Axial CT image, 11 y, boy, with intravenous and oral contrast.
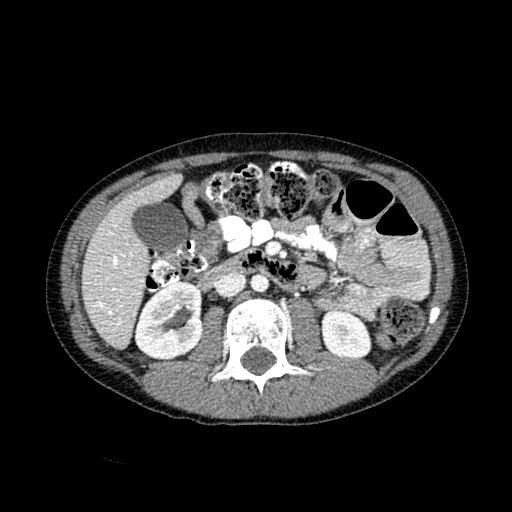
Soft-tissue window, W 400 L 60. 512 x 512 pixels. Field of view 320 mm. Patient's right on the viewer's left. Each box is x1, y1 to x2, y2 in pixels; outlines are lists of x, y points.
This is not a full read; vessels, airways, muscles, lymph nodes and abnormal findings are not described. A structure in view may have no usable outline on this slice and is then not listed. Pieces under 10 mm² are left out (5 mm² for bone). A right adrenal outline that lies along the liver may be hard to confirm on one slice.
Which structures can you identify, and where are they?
[{"structure": "spinal canal", "location": ["x1=243 y1=348 x2=273 y2=373"]},
{"structure": "liver", "location": ["outline [171, 174, 181, 175, 174, 190, 163, 199, 139, 206, 131, 215, 133, 233, 147, 252, 147, 272, 129, 341, 126, 346, 116, 348, 99, 333, 84, 304, 82, 272, 86, 251, 99, 224, 119, 201]"]},
{"structure": "gallbladder", "location": ["x1=132 y1=202 x2=187 y2=250"]},
{"structure": "duodenum", "location": ["outline [251, 249, 263, 250, 269, 258, 287, 260, 294, 263, 298, 273, 296, 288, 294, 290, 283, 291, 266, 274, 247, 271, 229, 271, 220, 276, 206, 291, 202, 291, 199, 288, 198, 281, 203, 275, 236, 254]"]},
{"structure": "small intestine", "location": ["x1=181 y1=180 x2=204 y2=229", "outline [362, 178, 372, 178, 390, 189, 423, 232, 431, 281, 429, 293, 422, 302, 392, 295, 383, 301, 372, 322, 352, 311, 318, 310, 312, 305, 318, 295, 339, 292, 352, 279, 341, 273, 322, 252, 296, 247, 278, 238, 267, 239, 233, 254, 224, 249, 225, 229, 218, 218, 234, 215, 252, 225, 272, 216, 294, 222, 310, 214, 320, 222, 339, 190, 349, 181]"]},
{"structure": "large intestine", "location": ["outline [211, 221, 220, 222, 223, 228, 222, 246, 215, 262, 193, 279, 180, 278, 146, 295, 146, 285, 152, 259, 148, 250, 169, 252, 184, 242, 193, 228, 201, 233]", "outline [278, 160, 293, 161, 309, 175, 317, 168, 330, 170, 338, 175, 340, 187, 327, 198, 311, 203, 301, 215, 291, 220, 273, 211, 268, 211, 262, 220, 251, 222, 237, 213, 220, 216, 203, 199, 200, 183, 206, 175, 242, 163, 255, 164, 264, 171]", "x1=381 y1=297 x2=425 y2=345"]},
{"structure": "right kidney", "location": ["outline [177, 282, 191, 284, 200, 292, 199, 339, 192, 348, 180, 355, 171, 358, 155, 358, 145, 353, 136, 341, 138, 321, 150, 298]"]},
{"structure": "left kidney", "location": ["x1=322 y1=312 x2=370 y2=358"]},
{"structure": "bones", "location": ["outline [250, 299, 268, 300, 282, 311, 287, 329, 284, 343, 286, 360, 290, 365, 308, 373, 286, 372, 280, 376, 268, 378, 261, 391, 250, 379, 236, 379, 232, 376, 214, 381, 212, 379, 225, 368, 229, 360, 228, 317, 234, 308] with a hole [259, 344, 268, 348, 277, 360, 265, 373, 257, 376, 241, 365, 240, 357, 252, 345]", "x1=430 y1=307 x2=439 y2=322"]},
{"structure": "skin surface", "location": ["outline [225, 132, 296, 132, 344, 140, 404, 162, 436, 190, 461, 239, 469, 288, 465, 312, 455, 336, 438, 361, 420, 379, 378, 405, 322, 423, 209, 425, 147, 409, 98, 383, 69, 356, 51, 325, 45, 285, 54, 239, 70, 210, 93, 185, 128, 162, 184, 140]"]}]